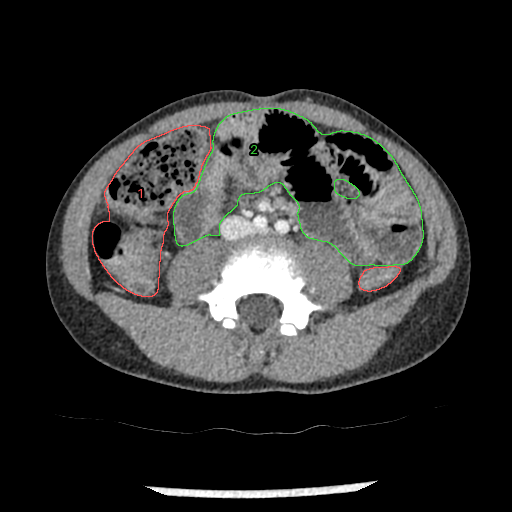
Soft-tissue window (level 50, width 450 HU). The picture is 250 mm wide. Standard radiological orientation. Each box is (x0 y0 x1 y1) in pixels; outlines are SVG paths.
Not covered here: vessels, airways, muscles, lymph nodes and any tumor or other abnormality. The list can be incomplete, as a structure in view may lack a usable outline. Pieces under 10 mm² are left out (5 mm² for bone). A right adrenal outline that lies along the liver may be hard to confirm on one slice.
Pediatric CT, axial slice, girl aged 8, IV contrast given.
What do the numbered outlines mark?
1: large intestine
2: small intestine
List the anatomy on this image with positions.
| Label | Position |
|---|---|
| Small intestine | outline M259 108L293 112L311 122L322 134L352 131L379 143L394 159L420 206L423 238L412 259L393 265L350 263L330 243L309 238L302 232L297 215L299 206L279 182L259 192L242 194L237 205L220 222L219 235L209 234L187 245H178L174 235V207L182 195L196 188L212 151L218 124L230 114Z with a hole M337 179L353 185L359 194L355 198L338 194L334 189Z |
| Large intestine | outline M187 125L209 128L211 148L193 189L181 193L167 213L157 292L152 296L137 295L118 284L104 268L94 251L92 231L98 223L109 220L104 191L133 150L146 140Z; (358 266 400 291) |
| Bones | outline M254 248L267 253L285 254L293 264L294 273L303 281L301 293L317 306L309 313L306 324L293 335H286L281 331L280 319L284 307L273 295L249 293L239 297L235 303L237 316L232 327H225L221 321L215 319L208 303L202 298L221 281L225 266L234 256Z |
| Skin surface | outline M218 90L262 96L290 90L331 94L359 107L390 128L436 171L451 192L465 223L470 277L461 316L448 338L432 354L393 375L336 391L220 394L182 389L123 373L92 357L72 338L54 309L46 277L48 237L64 194L92 156L122 131L172 102Z |